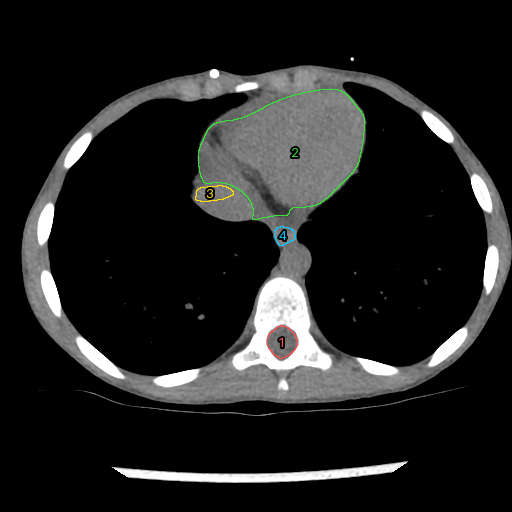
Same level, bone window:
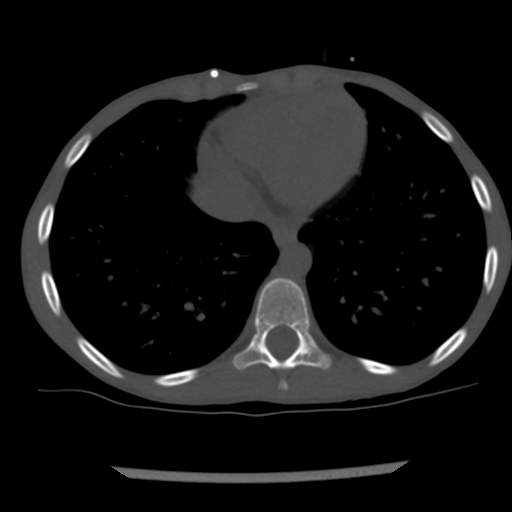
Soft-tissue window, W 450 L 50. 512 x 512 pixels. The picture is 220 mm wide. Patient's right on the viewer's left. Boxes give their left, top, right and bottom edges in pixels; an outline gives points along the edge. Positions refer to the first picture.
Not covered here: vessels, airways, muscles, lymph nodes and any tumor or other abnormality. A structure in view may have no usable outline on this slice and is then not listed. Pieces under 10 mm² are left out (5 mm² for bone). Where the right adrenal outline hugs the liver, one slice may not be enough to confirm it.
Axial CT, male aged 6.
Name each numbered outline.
1: vertebral canal
2: heart
3: liver
4: esophagus
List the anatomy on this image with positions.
The vertebral canal is at left=267, top=325, right=297, bottom=358. The right lung is at outline (227, 94) (242, 94) (245, 98) (238, 105) (220, 112) (203, 130) (197, 143) (196, 171) (189, 181) (189, 197) (200, 210) (218, 220) (252, 220) (264, 224) (279, 255) (257, 288) (241, 332) (222, 353) (204, 365) (172, 373) (147, 375) (129, 371) (97, 349) (74, 326) (62, 306) (48, 250) (56, 201) (68, 171) (90, 143) (105, 128) (137, 106) (150, 100) (195, 102). Left lung: outline (349, 82) (374, 88) (412, 110) (438, 138) (448, 144) (467, 173) (471, 191) (483, 213) (487, 248) (479, 298) (458, 329) (426, 357) (408, 365) (391, 365) (351, 355) (333, 345) (314, 318) (306, 288) (312, 252) (298, 240) (298, 231) (312, 220) (310, 216) (316, 209) (360, 172) (366, 149) (366, 114) (345, 89). The heart is at outline (319, 89) (341, 90) (364, 117) (357, 166) (327, 198) (316, 205) (293, 207) (287, 215) (252, 219) (252, 205) (240, 190) (226, 183) (203, 182) (198, 150) (212, 124) (246, 116) (287, 96). Esophagus at left=274, top=226, right=295, bottom=245. Liver at left=195, top=185, right=233, bottom=201. The bone is at left=37, top=203, right=53, bottom=244; outline (45, 270) (51, 275) (59, 298) (60, 314) (58, 316) (51, 310) (48, 305) (41, 287) (40, 277) (42, 272); left=64, top=133, right=91, bottom=167; outline (78, 337) (83, 338) (102, 354) (115, 366) (123, 377) (119, 378) (110, 375) (90, 361) (78, 347) (76, 341); left=154, top=370, right=198, bottom=387; outline (277, 277) (290, 279) (301, 289) (309, 317) (308, 332) (318, 348) (331, 361) (326, 369) (305, 365) (276, 369) (263, 363) (237, 369) (232, 363) (234, 356) (248, 346) (256, 332) (254, 318) (263, 287) with a hole (282, 324) (296, 333) (298, 345) (288, 357) (278, 360) (267, 347) (266, 338) (271, 329); left=236, top=82, right=257, bottom=90; left=279, top=380, right=287, bottom=389; left=358, top=358, right=397, bottom=375; left=422, top=112, right=452, bottom=142; outline (462, 328) (465, 328) (467, 332) (465, 339) (462, 343) (439, 363) (432, 366) (429, 365) (432, 356) (436, 350) (452, 335); left=471, top=174, right=492, bottom=211; left=484, top=246, right=498, bottom=292. The body surface (skin) is at outline (292, 66) (325, 66) (382, 82) (440, 118) (489, 177) (510, 214) (510, 281) (497, 296) (471, 342) (448, 365) (422, 383) (388, 395) (311, 405) (178, 405) (141, 397) (101, 379) (48, 334) (36, 318) (24, 287) (22, 240) (26, 222) (60, 158) (72, 141) (113, 104) (168, 80) (200, 72) (213, 77) (222, 72) (247, 75).